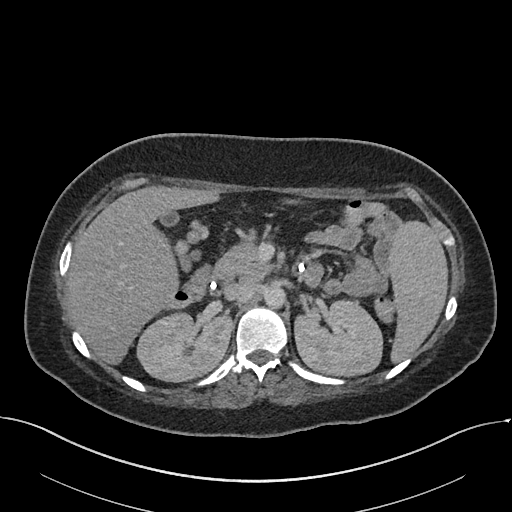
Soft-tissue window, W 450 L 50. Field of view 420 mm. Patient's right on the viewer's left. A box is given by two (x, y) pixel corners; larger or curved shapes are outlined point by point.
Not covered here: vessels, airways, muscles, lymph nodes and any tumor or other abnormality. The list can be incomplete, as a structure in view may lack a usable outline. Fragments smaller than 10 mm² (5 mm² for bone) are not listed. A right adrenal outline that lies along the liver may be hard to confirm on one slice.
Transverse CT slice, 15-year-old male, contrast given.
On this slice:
| Label | Position |
|---|---|
| Liver | outline (151, 186) (212, 190) (220, 198) (200, 205) (168, 208) (151, 222) (169, 243) (177, 268) (177, 287) (141, 326) (123, 359) (112, 365) (94, 352) (72, 320) (70, 269) (76, 246) (92, 221) (120, 197); (281, 197)-(309, 205); 95.8 cm² |
| Right kidney | outline (174, 312) (184, 312) (193, 320) (187, 340) (189, 347) (204, 326) (216, 316) (227, 315) (232, 321) (227, 349) (220, 362) (207, 373) (182, 382) (152, 377) (136, 354) (143, 331); 32.8 cm² |
| Gallbladder | (160, 210)-(179, 227); 1.9 cm² |
| Large intestine | outline (205, 264) (211, 264) (213, 267) (211, 273) (212, 276) (205, 283) (205, 296) (198, 301) (190, 303) (187, 307) (182, 309) (162, 310) (162, 307) (166, 300) (193, 274) (197, 268); outline (194, 220) (199, 220) (206, 225) (209, 230) (209, 234) (204, 240) (193, 244) (189, 248) (187, 253) (181, 256) (176, 256) (173, 251) (174, 245) (178, 239) (183, 238) (186, 235) (190, 223); (340, 199)-(388, 227); (374, 294)-(396, 324); 22.4 cm² |
| Small intestine | outline (194, 248) (199, 248) (201, 250) (202, 257) (199, 261) (194, 261) (192, 263) (192, 270) (186, 273) (179, 267) (176, 258) (186, 256); outline (301, 252) (303, 252) (305, 258) (310, 260) (317, 260) (324, 268) (323, 275) (317, 286) (314, 288) (309, 286) (302, 278) (295, 277) (291, 272) (292, 266); (303, 225)-(363, 251); outline (388, 210) (393, 211) (403, 220) (394, 232) (387, 255) (388, 290) (366, 297) (357, 297) (344, 291) (336, 296) (327, 294) (322, 289) (322, 285) (329, 278) (337, 278) (341, 281) (345, 275) (351, 274) (354, 270) (353, 260) (356, 254) (371, 261) (373, 260) (373, 249) (378, 238) (367, 230) (374, 219); 33.8 cm² |
| Duodenum | (207, 278)-(223, 297); 1.9 cm² |
| Pancreas | outline (252, 227) (256, 230) (258, 235) (256, 244) (258, 259) (271, 264) (273, 267) (261, 280) (226, 284) (221, 277) (213, 276) (215, 265) (229, 249) (248, 236) (248, 231); 12.6 cm² |
| Spinal canal | (246, 349)-(273, 365) |
| Left kidney | outline (337, 300) (350, 300) (358, 304) (374, 320) (381, 332) (381, 359) (377, 367) (369, 373) (352, 377) (325, 375) (309, 367) (298, 351) (294, 323) (299, 314) (326, 328) (334, 336) (342, 337) (346, 334) (347, 331) (336, 324) (329, 314) (330, 306); 33.2 cm² |
| Spleen | outline (412, 220) (427, 224) (437, 237) (446, 262) (447, 290) (439, 316) (429, 334) (409, 357) (394, 363) (390, 355) (397, 331) (398, 310) (388, 262) (397, 231); 40.8 cm² |
| Bones | (60, 244)-(70, 274); outline (75, 332) (83, 340) (89, 354) (88, 356) (84, 355) (76, 347) (73, 340) (73, 335); outline (124, 377) (139, 382) (143, 386) (144, 390) (142, 391) (132, 387) (123, 379); outline (254, 308) (270, 310) (280, 318) (285, 328) (285, 343) (277, 353) (257, 346) (247, 353) (245, 358) (259, 367) (275, 359) (278, 359) (279, 363) (274, 367) (268, 367) (261, 381) (252, 368) (246, 368) (242, 365) (240, 371) (234, 371) (230, 368) (221, 378) (210, 383) (199, 384) (231, 356) (233, 356) (235, 362) (232, 366) (233, 368) (239, 363) (236, 357) (238, 327) (242, 317); outline (291, 364) (296, 364) (302, 369) (313, 374) (326, 378) (341, 380) (342, 383) (320, 383) (305, 378) (301, 376); outline (406, 360) (409, 360) (409, 362) (404, 368) (395, 375) (391, 377) (386, 377) (393, 368); (445, 238)-(452, 243); (446, 298)-(456, 319) |
| Skin surface | outline (172, 132) (363, 140) (400, 150) (430, 166) (469, 207) (491, 260) (497, 315) (491, 337) (481, 354) (454, 379) (398, 413) (361, 423) (322, 425) (274, 437) (199, 437) (148, 429) (113, 417) (77, 397) (36, 364) (24, 334) (26, 287) (42, 229) (64, 189) (101, 156) (133, 140) |